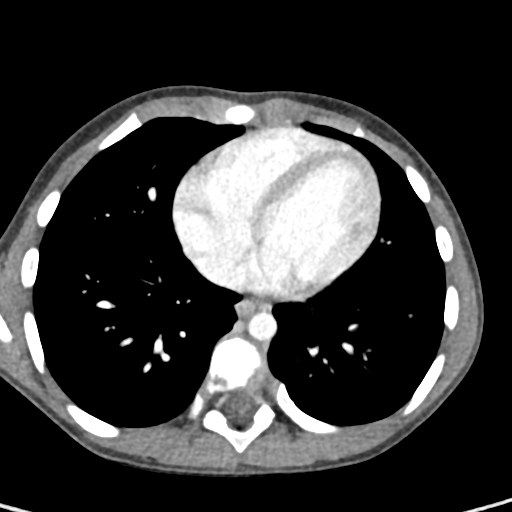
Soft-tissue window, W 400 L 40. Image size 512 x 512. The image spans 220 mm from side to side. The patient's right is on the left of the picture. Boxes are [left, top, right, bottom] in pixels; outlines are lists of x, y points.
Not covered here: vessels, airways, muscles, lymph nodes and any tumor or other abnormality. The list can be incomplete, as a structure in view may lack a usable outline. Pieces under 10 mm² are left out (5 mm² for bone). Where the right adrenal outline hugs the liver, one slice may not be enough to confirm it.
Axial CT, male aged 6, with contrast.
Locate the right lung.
Outline 157,118 192,118 214,126 242,128 238,135 212,147 189,165 177,181 171,198 171,225 181,253 202,278 236,294 238,299 231,305 235,320 231,328 215,340 205,374 191,400 176,415 158,423 115,425 81,407 52,374 38,330 34,285 38,276 40,247 66,189 93,158 with a hole 150,185 158,190 158,198 153,204 145,194 with a hole 98,299 109,299 116,307 113,310 96,308 93,304 with a hole 160,332 164,336 164,349 172,357 169,362 162,362 151,355 153,340 with a hole 129,335 135,338 132,344 124,348 116,346.
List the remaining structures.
Heart: outline 278,127 302,130 354,149 370,165 378,191 376,227 365,249 320,288 294,299 261,297 224,287 208,278 184,248 173,215 178,187 200,160 235,138
Spinal canal: [224, 393, 255, 421]
Esophagus: [236, 298, 259, 316]
Left lung: outline 312,126 325,126 360,138 401,169 427,213 443,265 443,327 427,370 402,405 384,417 363,423 331,423 303,411 290,396 284,382 272,372 268,360 270,347 278,335 275,308 307,310 313,316 318,306 348,292 364,276 380,247 393,242 381,232 384,199 380,178 371,160 351,143 315,131 with a hole 351,319 362,325 354,334 345,330 with a hole 342,339 356,348 353,358 340,347 with a hole 315,343 320,345 320,353 312,359 305,347 with a hole 368,345 373,351 368,355 366,365 374,374 372,376 361,366 360,351
Skeleton: [0, 317, 11, 341]; [21, 248, 38, 286]; outline 28,312 32,315 35,322 39,342 43,353 42,371 40,371 34,363 25,336 24,317; [37, 191, 59, 225]; outline 71,405 112,426 117,431 117,434 110,437 104,437 89,432 83,428 68,411 68,406; outline 132,114 135,114 140,125 120,139 106,147 100,148 100,144; [193, 396, 202, 415]; outline 263,404 267,405 274,415 270,423 240,452 223,435 204,425 204,418 206,414 210,411 215,410 225,418 225,423 231,430 237,432 245,432 253,425 254,416; [208, 383, 223, 392]; [210, 338, 260, 388]; [225, 105, 253, 123]; outline 280,384 284,386 288,397 299,410 306,415 327,424 335,429 333,431 324,433 310,431 305,429 293,420 278,403 277,392; [354, 128, 363, 135]; outline 440,355 444,357 442,368 430,390 415,408 408,413 405,413 405,410 412,400 417,388 422,382 434,361; [406, 166, 429, 201]; [436, 226, 452, 261]; [444, 286, 458, 328]
Outer skin contour: outline 179,85 251,92 308,92 358,106 398,132 433,170 451,199 471,246 481,285 483,323 479,345 467,372 446,399 403,439 375,457 344,469 305,475 208,477 137,469 90,452 1,381 1,228 10,220 44,164 79,128 126,98